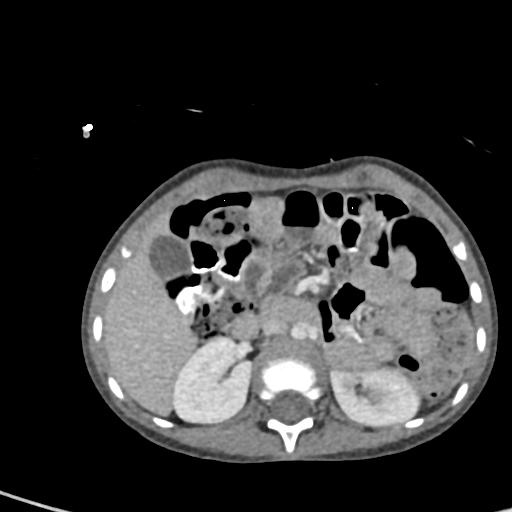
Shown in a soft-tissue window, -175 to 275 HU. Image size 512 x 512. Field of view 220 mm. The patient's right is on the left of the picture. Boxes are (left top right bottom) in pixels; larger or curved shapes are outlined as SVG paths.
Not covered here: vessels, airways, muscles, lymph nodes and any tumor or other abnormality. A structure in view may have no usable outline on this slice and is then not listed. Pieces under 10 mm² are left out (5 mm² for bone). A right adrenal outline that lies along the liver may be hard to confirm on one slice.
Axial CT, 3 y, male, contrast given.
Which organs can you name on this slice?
Spinal canal, liver, gallbladder, duodenum, small intestine, large intestine, right kidney and left kidney.
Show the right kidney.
Outline M221 338L231 339L236 345L235 361L220 378L221 381L230 375L237 364L248 362L251 366L245 401L234 415L222 421L207 424L185 421L178 416L173 405L178 375L200 347Z.
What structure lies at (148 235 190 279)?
Gallbladder.
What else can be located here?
- Spinal canal: (272 393 307 422)
- Liver: outline M164 211L168 213L166 231L149 240L146 261L169 303L183 318L194 348L175 376L169 413L160 415L136 402L112 372L104 343V312L106 299L123 266L136 251L146 230Z
- Duodenum: outline M269 294H283L310 302L316 310L317 324L314 325L301 319L287 320L281 317H272L266 319L259 326L255 336L252 338H239L233 336L232 326L234 320L247 312H251L255 315L260 314L264 299Z
- Small intestine: outline M294 189L309 190L318 197L328 190L340 193L362 189L390 192L440 230L465 273L469 298L465 304L447 303L433 312L431 320L435 342L429 351L401 350L390 363L368 370L330 367L320 339L315 301L331 288L332 278L328 265L315 251H300L305 263L303 274L284 291L269 292L261 300L217 274L223 247L239 233L255 199L279 197Z
- Large intestine: outline M234 190L251 192L253 202L237 233L222 245L215 275L256 301L260 311L238 314L228 336L199 343L163 287L166 279L191 268L189 247L182 238L169 231V217L173 208L186 199Z; outline M447 305L461 306L467 313L473 330L474 350L459 384L444 400L435 402L426 398L415 381L393 362L403 352L426 354L434 348L437 332L433 316L437 310Z
- Left kidney: outline M383 367L394 368L413 382L420 396L417 412L401 423L379 427L362 425L351 420L336 401L330 384V371L335 369L368 372Z
- Bones: (93 317 102 340); (101 268 115 291); (108 378 123 398); (154 418 171 427); (261 360 318 399); outline M305 418H311L312 425L310 427L302 429L298 433L295 439L293 449L290 452L286 449V445L281 434L276 429L268 426V422L271 419L277 420L287 426H292Z; (406 418 423 427); (453 242 466 259); (453 384 467 403); (470 282 481 302); (477 328 485 351)
- Skin surface: outline M362 155L394 161L425 179L465 225L485 262L497 310V345L489 376L465 413L441 434L411 449L377 458L345 461L234 463L201 459L160 446L125 423L96 388L85 362L81 339L82 310L90 277L102 251L124 220L167 179L202 161L237 158L277 166L305 167Z